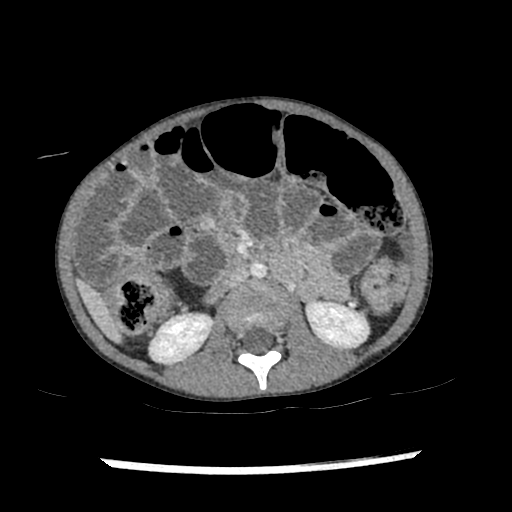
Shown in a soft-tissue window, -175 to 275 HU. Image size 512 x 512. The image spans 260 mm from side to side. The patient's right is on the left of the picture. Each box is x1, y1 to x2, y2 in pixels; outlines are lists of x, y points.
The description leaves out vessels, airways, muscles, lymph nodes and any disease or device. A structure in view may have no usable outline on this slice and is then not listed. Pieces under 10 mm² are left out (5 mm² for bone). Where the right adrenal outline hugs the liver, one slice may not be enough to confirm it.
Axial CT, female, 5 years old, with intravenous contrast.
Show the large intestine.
Outline [144, 268, 154, 271, 167, 281, 171, 287, 171, 301, 168, 309, 150, 325, 147, 331, 131, 335, 124, 332, 119, 325, 114, 314, 113, 302, 119, 284, 134, 271]; outline [248, 102, 264, 103, 318, 118, 364, 143, 385, 167, 399, 192, 408, 221, 404, 236, 397, 240, 378, 233, 318, 186, 279, 168, 261, 178, 243, 177, 221, 169, 202, 141, 202, 118, 220, 106]; x1=360 y1=256 x2=412 y2=319.
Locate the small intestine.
Outline [177, 124, 197, 127, 203, 150, 220, 171, 253, 181, 281, 180, 306, 186, 381, 238, 380, 246, 367, 265, 350, 278, 351, 294, 347, 301, 324, 298, 301, 301, 298, 286, 293, 280, 284, 284, 276, 281, 271, 276, 272, 268, 253, 258, 250, 249, 254, 241, 243, 227, 234, 230, 240, 236, 236, 243, 237, 252, 225, 263, 216, 281, 208, 286, 194, 284, 182, 267, 161, 271, 138, 266, 117, 283, 110, 307, 102, 295, 77, 274, 72, 259, 73, 239, 79, 214, 87, 199, 120, 159].
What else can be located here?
- Spinal canal: x1=243 y1=327 x2=271 y2=353
- Liver: outline [76, 278, 81, 279, 93, 289, 103, 300, 121, 334, 120, 342, 110, 339, 99, 328, 80, 295, 76, 284]
- Duodenum: outline [239, 256, 248, 257, 251, 260, 250, 264, 246, 268, 239, 269, 233, 272, 229, 277, 228, 287, 225, 293, 213, 303, 207, 305, 203, 300, 203, 295, 206, 291, 220, 280, 224, 273, 226, 265, 231, 260]
- Right kidney: x1=148 y1=312 x2=212 y2=364
- Left kidney: x1=305 y1=301 x2=369 y2=349
- Bones: outline [273, 350, 278, 352, 281, 356, 278, 361, 273, 364, 268, 370, 265, 377, 266, 387, 265, 389, 261, 389, 258, 379, 254, 372, 249, 367, 241, 364, 238, 361, 238, 358, 243, 353, 250, 353, 255, 356, 262, 356, 269, 351]
- Skin surface: outline [249, 97, 291, 100, 323, 110, 361, 131, 394, 159, 413, 186, 425, 213, 431, 240, 431, 283, 423, 311, 409, 335, 387, 356, 356, 375, 324, 389, 299, 395, 236, 402, 199, 401, 158, 389, 125, 373, 85, 342, 70, 318, 58, 286, 56, 235, 64, 208, 75, 188, 96, 165, 125, 142, 184, 110]